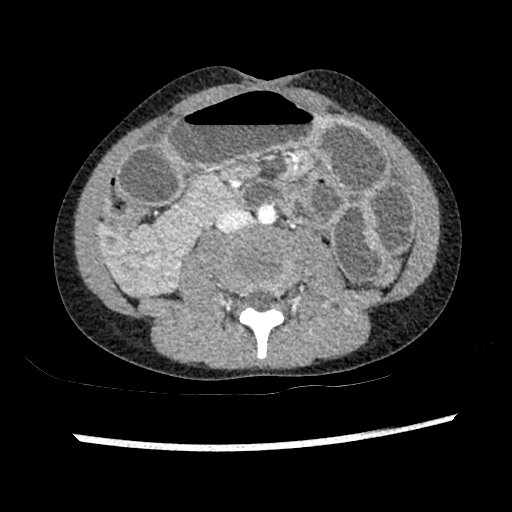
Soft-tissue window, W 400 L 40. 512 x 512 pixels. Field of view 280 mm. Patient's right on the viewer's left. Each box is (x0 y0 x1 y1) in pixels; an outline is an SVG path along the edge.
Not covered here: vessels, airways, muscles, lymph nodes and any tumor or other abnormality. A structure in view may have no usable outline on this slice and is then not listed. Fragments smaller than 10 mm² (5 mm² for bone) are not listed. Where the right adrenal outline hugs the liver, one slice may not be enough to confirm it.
CT, axial slice, girl, 9 years old, with intravenous contrast.
On this slice:
Small intestine: outline M264 86L282 91L320 117L355 120L379 140L391 159L388 175L404 184L413 198L415 221L409 249L392 257L375 279L353 283L342 271L330 240L322 232L289 219L273 204L263 203L252 210L234 208L218 214L201 231L183 262L177 289L147 296L127 295L115 283L104 262L99 246L98 223L125 232L162 214L170 204L147 207L124 194L116 180L119 161L133 148L159 141L171 121L182 112L236 92Z
Large intestine: outline M111 177H114L117 189L129 201L145 210V215L143 218L135 225L127 229L114 227L106 223L101 217V209L105 191L108 181Z; outline M396 257H402L404 259L396 280L393 283L386 286L379 287L374 285L373 282L381 276L390 262Z
Bones: outline M248 307L252 308L257 312H265L271 309H275L279 311L284 318L281 323L272 327L269 331L267 338L266 355L263 358H259L257 356V340L253 329L249 325L244 324L239 320L240 314Z
Skin surface: outline M216 66L232 68L264 81L316 69L348 76L375 95L434 159L457 205L461 229L460 258L447 303L433 323L411 343L367 365L330 375L200 381L166 375L121 359L94 343L74 323L60 296L53 260L56 221L72 180L100 142L147 97L184 74Z